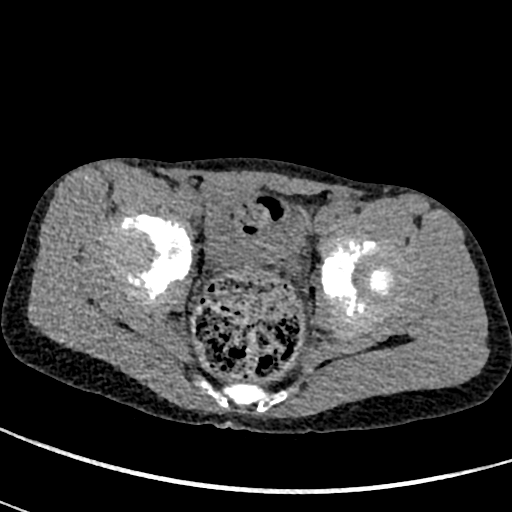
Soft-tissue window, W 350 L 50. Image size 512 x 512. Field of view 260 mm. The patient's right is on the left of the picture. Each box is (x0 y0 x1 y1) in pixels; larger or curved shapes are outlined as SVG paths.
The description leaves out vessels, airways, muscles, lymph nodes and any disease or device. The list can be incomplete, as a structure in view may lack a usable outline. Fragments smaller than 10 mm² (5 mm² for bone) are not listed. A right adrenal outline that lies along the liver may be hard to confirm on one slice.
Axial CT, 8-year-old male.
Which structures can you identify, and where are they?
Large bowel at outline M246 190L276 192L285 197L291 206V217L278 241L271 247L257 248L250 246L237 238L230 227V208L240 194Z. The bladder is at outline M207 198L219 202L226 208L228 226L232 235L247 248L265 251L275 247L281 241L299 210L305 219V239L295 251L274 261L237 266L209 265L205 258V204Z. Rectum: outline M246 267L266 268L285 276L296 288L305 309V348L293 369L275 384L220 381L199 366L192 347L189 315L203 282L217 272Z. Head of the left femur at outline M382 267L388 268L393 272L394 290L390 295L386 297L377 298L372 295L369 291L368 279L371 271L376 268Z. Remaining bones: outline M132 213L160 218L172 225L177 224L185 232L191 247V260L185 275L180 279L170 281L164 290L153 298L150 297L141 275L152 268V264L160 254L146 232L134 226H122L124 220Z; (201 382 218 397); outline M239 384L255 386L266 396L267 400L263 404L265 408L263 411L258 410L257 401H252L249 403H238L225 391L227 388Z; (271 392 285 403); outline M350 239L359 244L363 242H373L374 246L361 254L353 263L350 282L355 289V305L352 313L349 315L346 312V308L339 305L335 299L324 290L322 283V267L325 260Z. Body surface (skin) at outline M232 157L292 162L354 180L402 186L426 194L451 210L477 240L501 302L510 316V377L481 403L450 415L380 429L279 435L178 423L142 413L35 371L16 358L1 341V294L14 268L30 216L42 194L59 177L83 164L108 158L182 161Z.